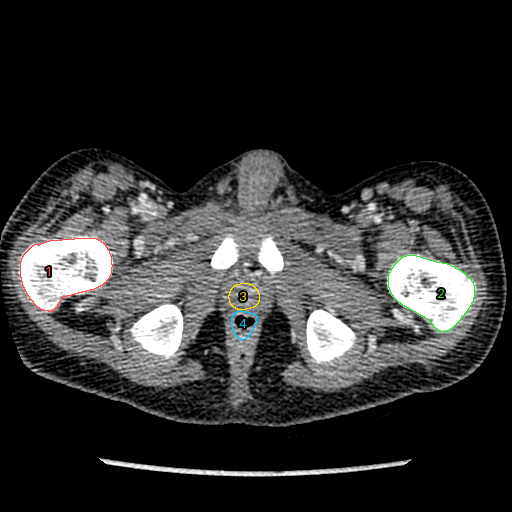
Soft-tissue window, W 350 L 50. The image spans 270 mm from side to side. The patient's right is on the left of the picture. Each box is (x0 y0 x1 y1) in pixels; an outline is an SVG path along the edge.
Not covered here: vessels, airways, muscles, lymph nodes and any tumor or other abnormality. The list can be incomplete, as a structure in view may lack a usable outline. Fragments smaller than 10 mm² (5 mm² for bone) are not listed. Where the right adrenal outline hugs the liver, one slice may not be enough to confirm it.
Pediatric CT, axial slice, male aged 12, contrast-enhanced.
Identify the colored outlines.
1: right proximal femur
2: left proximal femur
3: prostate
4: rectum
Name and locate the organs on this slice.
- Right proximal femur: outline M74 238H96L103 242L111 256V274L106 282L94 289L64 296L51 311L40 309L29 298L22 285L21 258L34 244Z; 13.9 cm²
- Prostate: (228 283 259 309); 1.9 cm²
- Rectum: (231 311 257 339); 1.6 cm²
- Left proximal femur: outline M406 255L450 264L464 272L473 282V301L451 329L437 330L429 320L402 305L391 294L387 281L388 274L393 265Z; 12.7 cm²
- Other bones: (131 304 183 357); (211 238 237 269); (259 238 283 272); (306 310 354 362)
- Skin surface: outline M87 148L124 156L177 188L192 184L217 166L251 150L275 152L302 175L330 191L343 190L382 170L408 162L448 164L464 173L479 189L499 235L509 293L495 341L480 365L450 387L412 395L351 415L281 428L177 423L50 381L30 369L23 360L1 299V225L33 182L51 164L66 154Z